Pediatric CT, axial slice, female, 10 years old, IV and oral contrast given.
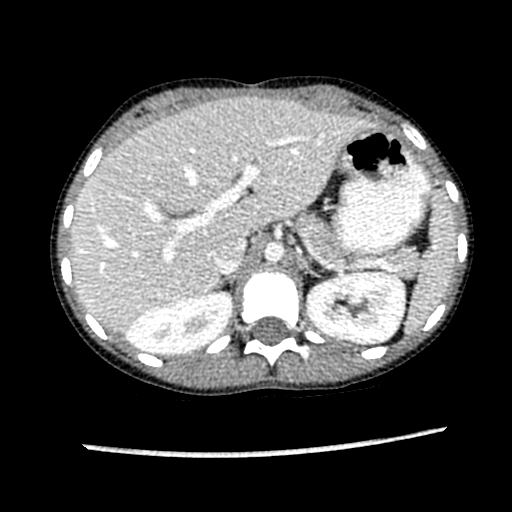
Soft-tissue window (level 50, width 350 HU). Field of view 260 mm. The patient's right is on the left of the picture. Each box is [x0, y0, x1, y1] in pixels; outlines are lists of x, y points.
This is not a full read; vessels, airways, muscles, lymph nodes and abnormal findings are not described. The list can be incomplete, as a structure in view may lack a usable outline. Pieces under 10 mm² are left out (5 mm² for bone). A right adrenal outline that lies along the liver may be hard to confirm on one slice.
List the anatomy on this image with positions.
Liver: outline 235,95 288,98 314,110 358,117 376,125 358,130 344,141 327,183 307,207 257,227 248,234 241,259 229,275 204,293 146,307 120,335 108,330 82,303 72,270 71,228 82,187 105,156 137,130 184,108
Right kidney: outline 220,291 228,292 232,298 227,323 213,339 194,351 182,355 157,354 135,347 126,338 132,324 147,310
Vertebral canal: [254, 318, 287, 344]
Left adrenal: [294, 245, 318, 277]
Pancreas: outline 304,210 308,210 316,214 326,222 333,243 337,249 346,256 346,259 343,262 330,261 315,248 298,219 299,214; [385, 245, 419, 278]
Left kidney: outline 359,272 386,273 401,280 405,287 405,308 401,322 394,334 380,343 358,344 330,337 311,322 306,310 306,297 315,286 331,278
Stomach: outline 374,129 386,130 407,141 425,164 432,187 426,211 410,237 382,254 360,258 341,250 332,234 331,220 338,204 340,187 347,178 339,165 343,148 356,134
Spleen: outline 436,189 444,191 453,213 455,230 453,267 449,282 439,302 427,319 414,332 406,335 403,329 420,261 430,245 428,230 432,196
Bone: [61, 258, 71, 283]; [63, 206, 73, 226]; [84, 150, 101, 175]; [86, 314, 106, 339]; [138, 354, 161, 366]; [208, 336, 228, 353]; [242, 272, 297, 327]; outline 287,338 292,338 298,347 306,346 308,348 307,356 305,357 298,351 294,351 292,349 285,349 271,363 261,353 256,351 246,353 244,351 246,345 253,340 257,340 266,346 274,346; [306, 331, 323, 342]; [362, 347, 385, 359]; [404, 128, 425, 149]; [424, 306, 444, 329]; [446, 182, 457, 201]; [457, 234, 466, 260]
Body surface (skin): outline 283,76 331,76 365,86 413,118 446,157 465,189 473,222 472,263 455,312 437,338 404,364 374,379 338,389 270,389 198,396 161,389 123,373 96,354 80,337 64,312 54,286 50,233 55,207 71,169 108,117 128,98 150,86 184,78 255,82